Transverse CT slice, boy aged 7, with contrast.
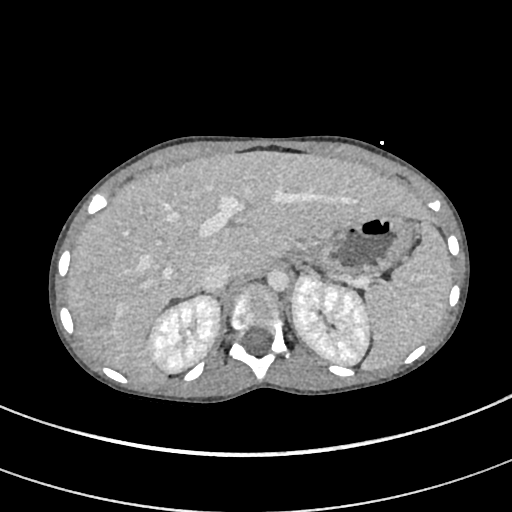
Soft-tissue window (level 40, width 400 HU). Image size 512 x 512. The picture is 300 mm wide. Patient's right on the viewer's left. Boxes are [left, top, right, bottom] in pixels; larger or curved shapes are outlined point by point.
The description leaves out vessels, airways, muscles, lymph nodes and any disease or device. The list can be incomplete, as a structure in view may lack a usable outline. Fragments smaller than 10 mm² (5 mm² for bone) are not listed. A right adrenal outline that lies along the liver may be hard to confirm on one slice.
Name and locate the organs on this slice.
- Spinal canal: [244, 329, 271, 354]
- Liver: outline 250,152 315,155 361,165 409,191 439,224 398,214 375,215 299,239 264,266 232,277 228,276 227,264 212,265 201,273 198,290 171,298 149,326 148,355 152,364 166,375 165,379 134,377 99,360 80,337 68,300 71,256 83,230 120,191 144,177 201,158; 128.3 cm²
- Spleen: outline 423,221 438,231 449,255 451,281 443,314 432,332 407,355 383,367 363,369 361,366 373,345 365,292 373,285 387,284 392,272 411,257 421,242; 25.9 cm²
- Stomach: outline 374,217 397,218 409,224 413,230 409,247 392,265 380,271 356,274 337,271 320,263 318,260 320,251 335,235 352,224; 13.7 cm²
- Pancreas: [305, 247, 319, 265]
- Right adrenal gland: [214, 287, 225, 305]
- Left adrenal gland: [300, 265, 320, 277]
- Right kidney: outline 199,295 212,296 219,304 219,328 213,344 209,351 192,366 175,373 162,371 155,365 150,355 149,340 152,328 163,312; 14.1 cm²
- Left kidney: outline 304,275 312,276 323,283 348,288 362,300 368,316 369,342 363,356 356,363 342,365 325,358 312,349 298,333 292,316 292,297 296,283; 18.0 cm²
- Bones: [58, 252, 69, 274]; [60, 309, 72, 331]; [88, 195, 105, 213]; [104, 368, 125, 382]; [186, 363, 203, 379]; outline 235,344 238,344 249,355 258,359 269,354 273,356 271,363 261,377 257,376 245,362 231,355 230,351; [233, 319, 241, 328]; [235, 300, 244, 314]; [272, 321, 285, 351]; [330, 366, 352, 375]; [406, 346, 424, 362]; [430, 201, 439, 210]; [448, 236, 457, 253]; [450, 287, 459, 304]
- Skin surface: outline 186,136 341,136 379,146 425,175 456,210 469,256 465,303 448,339 425,362 400,377 370,387 324,395 256,389 218,403 183,403 129,395 92,376 65,347 50,310 48,278 58,236 80,200 109,172 152,146